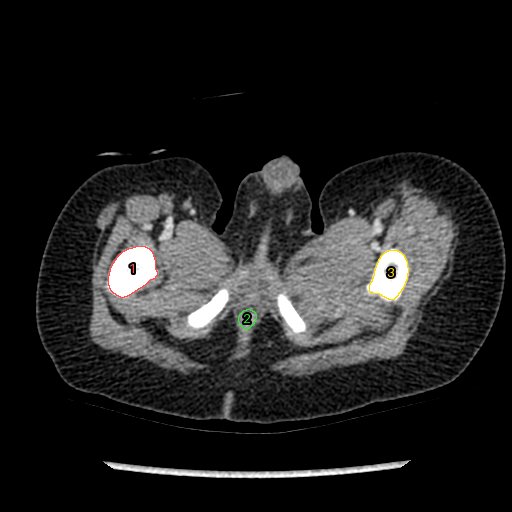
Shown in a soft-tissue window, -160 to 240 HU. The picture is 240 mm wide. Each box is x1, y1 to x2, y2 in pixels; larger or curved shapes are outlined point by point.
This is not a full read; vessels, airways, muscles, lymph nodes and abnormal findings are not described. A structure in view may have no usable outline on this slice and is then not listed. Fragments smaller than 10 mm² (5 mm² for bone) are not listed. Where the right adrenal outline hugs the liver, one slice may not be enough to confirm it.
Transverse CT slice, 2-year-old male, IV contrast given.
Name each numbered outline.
1: right proximal femur
2: rectum
3: left proximal femur
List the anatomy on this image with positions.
| Label | Position |
|---|---|
| Rectum | x1=238 y1=309 x2=256 y2=329 |
| Right proximal femur | x1=108 y1=246 x2=157 y2=297 |
| Left proximal femur | x1=369 y1=250 x2=408 y2=299 |
| Other bones | outline [223, 289, 227, 292, 227, 300, 223, 307, 203, 326, 195, 327, 190, 325, 188, 320, 189, 316, 203, 305, 208, 303, 220, 290]; outline [281, 294, 286, 297, 286, 299, 304, 323, 304, 328, 302, 330, 294, 331, 282, 315, 278, 305, 278, 298] |
| Skin surface | outline [410, 151, 431, 153, 451, 160, 479, 183, 494, 209, 507, 253, 507, 275, 493, 324, 470, 363, 449, 383, 425, 393, 330, 417, 248, 424, 183, 419, 131, 407, 78, 390, 57, 371, 38, 332, 38, 274, 48, 237, 60, 212, 77, 188, 97, 171, 121, 162, 181, 157, 200, 165, 229, 194, 254, 171, 277, 159, 293, 163, 310, 187, 319, 188, 352, 165, 378, 156] |